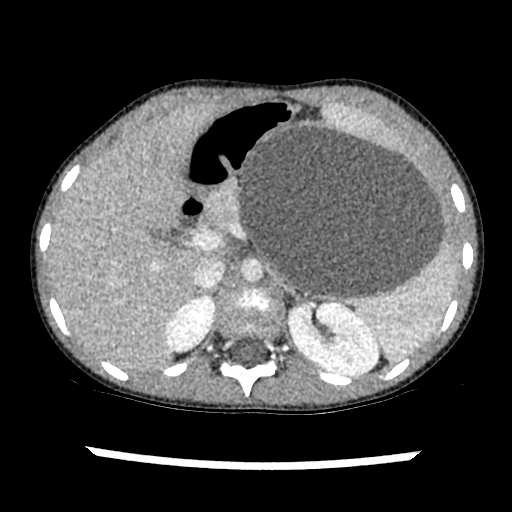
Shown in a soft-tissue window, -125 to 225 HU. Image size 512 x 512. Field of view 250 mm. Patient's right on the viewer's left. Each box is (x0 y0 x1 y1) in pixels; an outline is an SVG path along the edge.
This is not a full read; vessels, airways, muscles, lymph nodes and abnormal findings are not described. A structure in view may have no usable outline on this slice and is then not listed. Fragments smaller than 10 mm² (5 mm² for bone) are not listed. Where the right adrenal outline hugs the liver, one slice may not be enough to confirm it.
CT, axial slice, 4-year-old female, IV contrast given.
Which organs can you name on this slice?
Liver, right kidney, duodenum, stomach, pancreas, spinal canal, spleen and left kidney.
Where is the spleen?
Outline M327 102H340L367 110L401 128L430 154L451 193L461 237L457 281L436 330L415 352L396 363L386 358L373 329L351 304L307 295L286 281L257 251L242 222L240 177L254 150L268 136L293 122L320 120L321 106Z.
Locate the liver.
Outline M212 102H232L233 105L214 115L194 134L183 161L182 190L175 219L169 225L149 230L153 237L177 248L193 251L222 248L227 257L205 258L194 266L193 280L203 293L180 303L165 322L163 342L173 354L168 366L154 372H137L102 361L77 339L54 293L49 248L57 215L80 173L116 141L169 110Z.
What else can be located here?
Right kidney: (166 295 215 354)
Duodenum: (178 190 207 232)
Stomach: outline M273 97L291 101L297 110L296 117L266 135L251 151L237 176L227 178L205 195L187 189L184 184L186 163L190 148L201 131L216 117L232 108Z
Pancreas: (205 178 238 224)
Spinal canal: (230 336 267 366)
Left kidney: outline M301 303L311 306L312 323L324 337H329L332 332L316 317V309L321 304H341L356 314L368 326L377 341L378 358L375 364L362 374L343 375L326 370L306 358L293 339L288 319L291 308Z
Bones: (39 223 51 250); (50 298 68 334); (61 165 79 190); (101 362 127 380); (164 363 186 376); outline M271 361L274 363L276 367L274 372L269 376H259L251 385L248 395L245 394L240 382L236 378L231 376H225L221 370V367L224 363L230 366L240 365L248 370L257 365H265Z; (239 290 268 310); (320 372 350 385); (385 359 409 379); (441 300 457 330); (451 184 464 212); (462 243 473 268)
Skin surface: outline M333 78L371 82L405 99L438 130L469 178L483 229V273L469 321L446 354L418 379L390 395L349 409L304 415L215 413L151 405L105 387L74 365L56 345L40 317L30 276V241L36 212L50 180L70 153L127 104L151 90L174 82L221 79L281 85Z